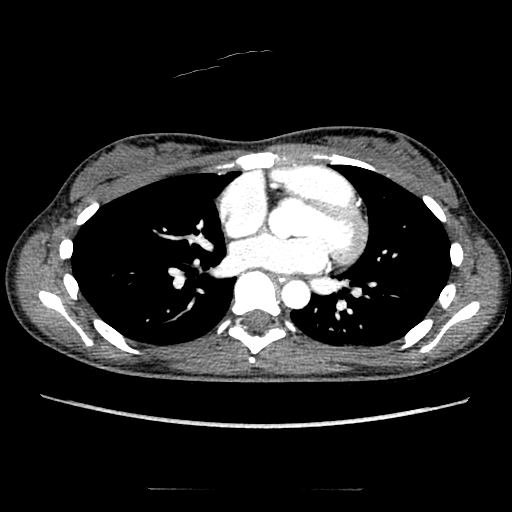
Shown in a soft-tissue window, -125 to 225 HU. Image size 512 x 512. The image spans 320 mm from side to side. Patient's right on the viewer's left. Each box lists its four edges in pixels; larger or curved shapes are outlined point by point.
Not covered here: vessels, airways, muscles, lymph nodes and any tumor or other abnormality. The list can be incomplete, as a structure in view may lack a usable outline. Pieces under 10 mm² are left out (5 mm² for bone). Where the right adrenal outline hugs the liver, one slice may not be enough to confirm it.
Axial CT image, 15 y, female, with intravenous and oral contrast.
Outlined structures:
[{"structure": "spinal canal", "location": ["left=244, top=309, right=270, bottom=333"]},
{"structure": "right lung", "location": ["outline (193, 170) (238, 173) (218, 202) (226, 254) (216, 271) (220, 276) (235, 279) (231, 305) (214, 330) (200, 339) (173, 347) (139, 345) (103, 321) (83, 301) (69, 266) (73, 236) (109, 199) (152, 180)"], "area": "86.9 cm²"},
{"structure": "left lung", "location": ["outline (338, 166) (355, 166) (374, 172) (419, 199) (439, 221) (449, 242) (449, 272) (444, 285) (421, 319) (397, 337) (386, 340) (320, 339) (309, 335) (292, 319) (294, 310) (303, 310) (316, 296) (335, 297) (333, 317) (338, 322) (343, 312) (349, 316) (355, 313) (348, 305) (348, 297) (371, 298) (362, 285) (353, 283) (353, 278) (346, 275) (368, 244) (368, 206) (353, 183) (337, 169) with a hole (384, 248) (388, 252) (377, 262) (375, 258) with a hole (371, 279) (378, 282) (375, 288) (364, 284) with a hole (330, 326) (336, 330) (344, 327) (346, 332) (330, 332) (327, 329)"], "area": "53.0 cm²"},
{"structure": "heart", "location": ["outline (300, 164) (327, 166) (353, 187) (367, 223) (363, 250) (350, 265) (334, 271) (294, 273) (239, 266) (228, 253) (224, 240) (219, 211) (222, 192) (233, 180) (251, 170)"], "area": "53.5 cm²"},
{"structure": "esophagus", "location": ["left=272, top=274, right=291, bottom=288"]},
{"structure": "right breast", "location": ["outline (160, 133) (194, 136) (211, 143) (217, 150) (114, 175) (92, 187) (66, 210) (74, 177) (87, 158) (104, 146) (122, 138)"], "area": "16.5 cm²"},
{"structure": "left breast", "location": ["outline (339, 127) (393, 130) (423, 145) (443, 163) (457, 183) (463, 201) (462, 219) (457, 218) (428, 187) (403, 168) (371, 155) (309, 143) (305, 140) (317, 133)"], "area": "17.9 cm²"},
{"structure": "bones", "location": ["outline (42, 291) (54, 294) (59, 298) (67, 315) (91, 341) (89, 345) (83, 340) (75, 327) (61, 313) (55, 309) (46, 306) (42, 302) (39, 297) (39, 294)", "left=60, top=240, right=71, bottom=258", "left=64, top=275, right=77, bottom=297", "left=77, top=204, right=97, bottom=223", "outline (96, 320) (100, 320) (114, 329) (122, 337) (125, 343) (134, 351) (125, 351) (108, 341) (97, 330) (94, 324)", "left=219, top=322, right=227, bottom=330", "outline (235, 326) (239, 326) (250, 336) (262, 337) (274, 328) (282, 330) (284, 332) (284, 335) (270, 342) (254, 353) (240, 340) (229, 333) (230, 329)", "left=233, top=272, right=279, bottom=315", "left=237, top=152, right=276, bottom=169", "outline (334, 155) (358, 160) (366, 163) (370, 167) (367, 168) (348, 163) (334, 163) (330, 159)", "outline (425, 320) (429, 320) (431, 322) (431, 326) (427, 332) (411, 345) (405, 346) (406, 335) (408, 332)", "outline (472, 302) (476, 302) (478, 304) (478, 308) (472, 316) (452, 324) (442, 333) (437, 342) (429, 350) (422, 350) (425, 346) (437, 337) (444, 326) (455, 314)", "left=424, top=196, right=445, bottom=220", "left=440, top=285, right=455, bottom=307", "left=450, top=244, right=462, bottom=265"]},
{"structure": "skin surface", "location": ["outline (322, 126) (385, 128) (423, 144) (451, 172) (474, 212) (510, 257) (510, 297) (502, 320) (492, 336) (468, 357) (427, 375) (381, 383) (210, 385) (151, 381) (121, 377) (71, 361) (39, 343) (14, 315) (4, 288) (3, 273) (15, 242) (76, 168) (99, 149) (116, 140) (146, 133) (182, 132) (228, 140) (258, 140)"]}]